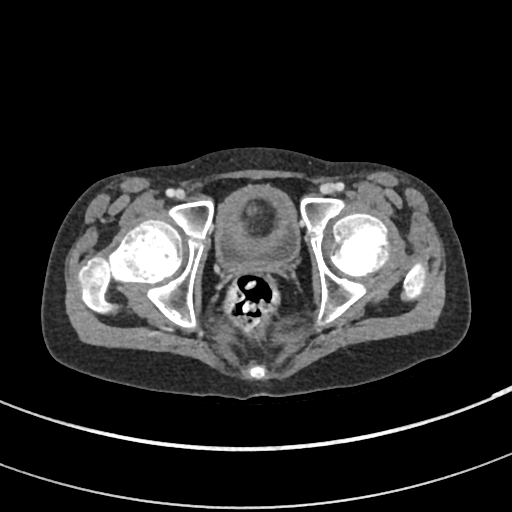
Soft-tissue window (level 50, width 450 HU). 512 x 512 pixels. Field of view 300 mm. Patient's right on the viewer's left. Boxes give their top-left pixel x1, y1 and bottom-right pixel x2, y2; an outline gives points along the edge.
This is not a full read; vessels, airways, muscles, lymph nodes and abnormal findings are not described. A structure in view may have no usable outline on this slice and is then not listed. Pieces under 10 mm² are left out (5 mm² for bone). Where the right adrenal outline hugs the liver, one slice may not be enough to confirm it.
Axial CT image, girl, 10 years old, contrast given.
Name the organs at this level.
Right proximal femur, urinary bladder, rectum, small intestine and left proximal femur.
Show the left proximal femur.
Outline [357, 214, 368, 215, 379, 220, 387, 230, 389, 246, 387, 261, 375, 271, 359, 276, 344, 272, 331, 259, 334, 225, 344, 217]; x1=404 y1=265 x2=424 y2=297.
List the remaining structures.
Right proximal femur: outline [149, 220, 168, 224, 178, 234, 181, 244, 181, 261, 178, 267, 169, 276, 155, 282, 111, 277, 103, 294, 104, 301, 112, 305, 111, 309, 107, 313, 92, 309, 82, 299, 83, 288, 79, 280, 81, 269, 95, 257, 107, 262, 125, 235, 135, 226]
Urinary bladder: outline [250, 185, 267, 185, 281, 190, 288, 195, 295, 207, 300, 247, 296, 256, 285, 263, 269, 266, 224, 266, 216, 258, 215, 224, 220, 206, 233, 192] with a hole [254, 198, 264, 200, 276, 213, 276, 225, 268, 234, 254, 235, 243, 223, 243, 208]
Rectum: outline [249, 273, 268, 274, 276, 281, 280, 293, 280, 300, 265, 340, 258, 345, 252, 345, 222, 309, 231, 282, 236, 277]
Small intestine: x1=246 y1=204 x2=259 y2=217
Other bones: outline [201, 200, 208, 200, 212, 204, 213, 213, 205, 236, 198, 241, 202, 245, 202, 251, 191, 292, 195, 323, 191, 327, 185, 327, 169, 319, 149, 298, 148, 292, 152, 288, 163, 286, 178, 278, 185, 270, 189, 260, 188, 243, 191, 238, 170, 215, 171, 209, 181, 204]; x1=251 y1=367 x2=263 y2=377; outline [305, 198, 332, 198, 342, 202, 343, 206, 339, 212, 327, 221, 322, 230, 321, 255, 326, 267, 335, 276, 360, 284, 365, 290, 341, 314, 327, 323, 322, 322, 319, 318, 322, 286, 316, 256, 311, 243, 315, 235, 303, 221, 300, 208]
Skin surface: outline [248, 146, 281, 148, 340, 163, 373, 162, 422, 180, 444, 203, 463, 251, 471, 315, 461, 340, 444, 355, 379, 381, 294, 397, 225, 399, 159, 393, 97, 379, 57, 361, 42, 334, 40, 306, 50, 252, 74, 203, 93, 184, 115, 174, 179, 164, 219, 150]